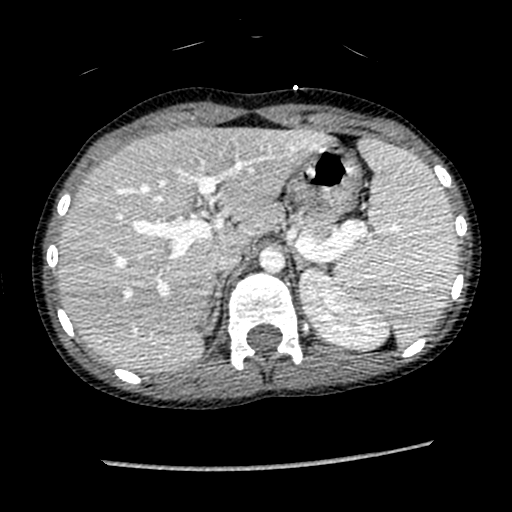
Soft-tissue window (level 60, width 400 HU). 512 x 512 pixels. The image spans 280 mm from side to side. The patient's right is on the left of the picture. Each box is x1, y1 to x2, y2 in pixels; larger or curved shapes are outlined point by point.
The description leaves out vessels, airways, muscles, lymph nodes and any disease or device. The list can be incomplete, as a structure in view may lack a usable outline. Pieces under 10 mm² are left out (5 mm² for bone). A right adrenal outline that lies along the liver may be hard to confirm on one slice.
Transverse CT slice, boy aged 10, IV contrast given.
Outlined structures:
Liver: outline [195, 127, 307, 130, 336, 137, 306, 155, 282, 183, 276, 199, 285, 210, 283, 222, 261, 236, 226, 274, 215, 281, 195, 326, 204, 345, 201, 357, 175, 371, 133, 371, 99, 355, 73, 328, 59, 286, 58, 249, 62, 224, 81, 180, 101, 159, 144, 136]; area 123.7 cm²
Right adrenal: outline [221, 279, 224, 280, 224, 283, 221, 291, 219, 311, 213, 330, 209, 334, 206, 334, 201, 326, 202, 320, 214, 297, 217, 285]; area 1.7 cm²
Vertebral canal: x1=247 y1=325 x2=280 y2=353
Stomach: outline [331, 143, 344, 144, 352, 149, 361, 164, 362, 184, 353, 206, 337, 219, 307, 215, 286, 208, 279, 195, 288, 177, 307, 156]; area 14.0 cm²
Pancreas: x1=285 y1=214 x2=335 y2=242; area 3.3 cm²
Left kidney: outline [308, 268, 325, 272, 341, 291, 381, 314, 389, 324, 387, 339, 368, 351, 342, 349, 323, 340, 310, 325, 300, 301, 299, 276]; area 13.7 cm²
Spleen: outline [361, 136, 399, 146, 423, 161, 435, 174, 455, 221, 458, 267, 449, 297, 434, 327, 400, 349, 396, 346, 394, 332, 386, 316, 343, 289, 331, 274, 332, 267, 355, 251, 372, 231, 368, 219, 368, 194, 373, 170, 358, 150, 357, 141]; area 48.1 cm²
Bone: x1=46 y1=245 x2=57 y2=267; x1=57 y1=194 x2=69 y2=215; x1=58 y1=310 x2=73 y2=336; x1=115 y1=369 x2=140 y2=383; outline [259, 273, 277, 278, 289, 292, 296, 317, 297, 342, 302, 354, 299, 363, 296, 363, 290, 354, 278, 351, 283, 335, 280, 329, 272, 323, 262, 321, 250, 328, 246, 334, 245, 340, 254, 353, 243, 358, 241, 369, 232, 364, 231, 336, 228, 331, 231, 295, 239, 282]; x1=302 y1=324 x2=308 y2=332; x1=403 y1=338 x2=425 y2=357; x1=434 y1=165 x2=451 y2=186; x1=451 y1=274 x2=463 y2=299; x1=456 y1=215 x2=466 y2=235
Body surface (skin): outline [189, 87, 236, 92, 311, 87, 344, 92, 398, 113, 446, 155, 459, 172, 475, 210, 481, 240, 481, 263, 467, 317, 455, 338, 439, 355, 406, 375, 377, 385, 331, 395, 275, 397, 212, 410, 157, 409, 129, 403, 92, 387, 70, 369, 48, 337, 34, 296, 32, 249, 44, 204, 62, 172, 96, 131, 148, 98]